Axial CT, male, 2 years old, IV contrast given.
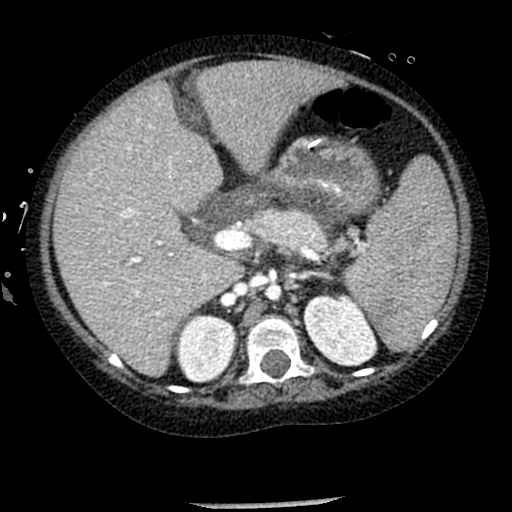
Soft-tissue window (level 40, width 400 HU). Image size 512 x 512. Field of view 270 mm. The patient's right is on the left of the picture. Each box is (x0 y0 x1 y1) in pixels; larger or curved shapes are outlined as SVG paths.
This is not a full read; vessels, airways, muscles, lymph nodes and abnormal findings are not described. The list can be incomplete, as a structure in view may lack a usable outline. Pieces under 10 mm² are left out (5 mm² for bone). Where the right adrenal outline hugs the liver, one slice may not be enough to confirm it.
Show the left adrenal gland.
At (297 270 333 280).
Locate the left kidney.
Outline M326 295L348 296L366 318L377 345L375 354L366 363L359 366L339 365L322 354L308 335L304 324L305 308L312 298Z.
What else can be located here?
- Spinal canal: (261 350 288 375)
- Liver: outline M156 82L166 83L171 106L180 125L209 147L217 170L216 186L194 208L183 213L169 208L177 217L181 241L187 246L233 261L244 271L228 287L194 307L182 319L171 340L166 371L153 376L130 365L86 323L60 271L53 226L61 183L80 144L118 106Z; outline M258 60L302 66L341 83L316 93L287 111L263 167L249 170L216 129L198 90L196 78L213 66Z
- Spleen: outline M418 154L431 157L445 179L455 213L456 254L443 303L424 323L413 345L394 351L385 343L342 276L366 250V228L370 219L389 200L405 168Z
- Stomach: outline M308 133L344 137L366 149L379 169L383 188L380 203L372 212L360 217H345L320 205L278 197L272 198L264 207L243 208L226 195L233 189L259 181L278 164L294 140Z
- Pancreas: outline M270 208L300 211L313 215L319 222L325 235L327 241L326 248L322 252L313 249L307 244L289 248L244 230V223L249 215Z
- Large intestine: outline M343 85L367 88L385 98L392 108V116L388 123L378 129L354 130L343 127L336 122L325 123L316 117L308 120L296 118L295 109L298 106L318 94Z
- Right kidney: outline M199 314L225 320L231 324L234 331L233 352L228 365L217 377L204 382H194L186 377L178 362L180 334L185 324Z
- Bones: (109 354 121 366); (170 386 187 392); outline M272 318L285 322L293 331L297 342L299 358L306 366L301 367L297 364L296 367L306 374L290 376L280 381L289 369L291 360L282 349L271 347L261 357L259 367L266 375L275 381L247 382L253 375L252 372L248 373L250 367L248 349L249 336L257 325Z; (354 368 373 375); (424 320 435 336)
- Skin surface: outline M227 34L293 36L328 42L367 56L398 76L432 107L459 143L473 170L485 209L489 237L487 283L479 314L469 337L450 365L421 392L383 413L347 423L285 425L219 438H192L159 432L124 415L95 392L61 352L38 312L26 271L24 210L38 174L63 131L95 94L140 60L174 44Z